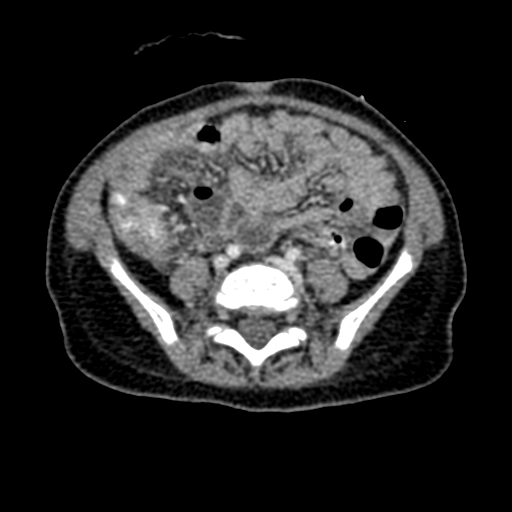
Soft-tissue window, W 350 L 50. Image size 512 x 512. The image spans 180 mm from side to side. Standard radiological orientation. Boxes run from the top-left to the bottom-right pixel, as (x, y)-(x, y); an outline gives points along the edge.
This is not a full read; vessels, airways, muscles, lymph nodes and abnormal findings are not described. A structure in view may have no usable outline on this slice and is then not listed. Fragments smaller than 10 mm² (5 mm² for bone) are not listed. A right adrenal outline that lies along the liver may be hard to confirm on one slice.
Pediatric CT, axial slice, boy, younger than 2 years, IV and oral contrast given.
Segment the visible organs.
| Structure | Location |
|---|---|
| Small intestine | outline (282, 109) (316, 115) (364, 139) (376, 155) (388, 162) (395, 176) (406, 205) (405, 219) (385, 263) (363, 280) (353, 281) (343, 270) (339, 260) (350, 248) (351, 241) (340, 227) (329, 222) (311, 223) (286, 231) (260, 252) (243, 251) (235, 243) (215, 252) (191, 247) (192, 224) (186, 212) (187, 191) (200, 183) (212, 187) (223, 185) (229, 179) (228, 168) (234, 165) (280, 179) (294, 174) (304, 166) (305, 156) (290, 139) (285, 140) (280, 152) (263, 149) (253, 159) (236, 146) (225, 154) (198, 151) (169, 153) (153, 169) (147, 193) (106, 180) (106, 173) (118, 154) (154, 132) (200, 120) (217, 122) (237, 111) (262, 115); 32.1 cm² |
| Large intestine | outline (108, 186) (133, 190) (149, 199) (158, 208) (165, 221) (171, 244) (169, 256) (165, 261) (162, 263) (147, 261) (127, 248) (117, 238) (107, 213); outline (325, 223) (341, 230) (349, 240) (348, 248) (337, 256) (331, 256) (316, 245) (304, 239) (293, 237) (290, 234) (292, 231) (300, 228); 5.7 cm² |
| Bones | outline (114, 260) (120, 265) (126, 275) (137, 288) (153, 302) (160, 306) (169, 315) (176, 337) (176, 339) (172, 342) (168, 343) (164, 340) (150, 313) (134, 294) (114, 275) (111, 269); outline (213, 327) (218, 327) (222, 331) (226, 329) (234, 330) (250, 347) (255, 350) (262, 349) (273, 337) (280, 333) (287, 332) (291, 328) (298, 328) (302, 330) (305, 334) (305, 337) (303, 339) (299, 339) (296, 345) (279, 349) (268, 355) (259, 364) (254, 365) (244, 354) (233, 346) (216, 341) (214, 338) (216, 335) (214, 333) (210, 334) (208, 332); outline (254, 265) (262, 265) (282, 272) (292, 286) (293, 291) (289, 297) (296, 300) (295, 304) (282, 310) (264, 305) (241, 305) (236, 308) (230, 308) (216, 300) (217, 295) (222, 290) (225, 279) (231, 273) (245, 266); outline (403, 252) (409, 255) (411, 268) (398, 278) (369, 308) (355, 330) (348, 346) (344, 349) (338, 347) (336, 345) (336, 341) (340, 332) (342, 320) (349, 313) (366, 302) (379, 289) (394, 269) |
| Skin surface | outline (283, 77) (320, 80) (363, 98) (421, 150) (447, 186) (459, 221) (466, 270) (465, 288) (455, 322) (453, 352) (447, 368) (433, 382) (412, 391) (349, 405) (296, 412) (247, 411) (164, 400) (125, 393) (94, 381) (72, 362) (66, 352) (45, 277) (48, 225) (56, 198) (68, 175) (109, 131) (154, 102) (214, 81) |